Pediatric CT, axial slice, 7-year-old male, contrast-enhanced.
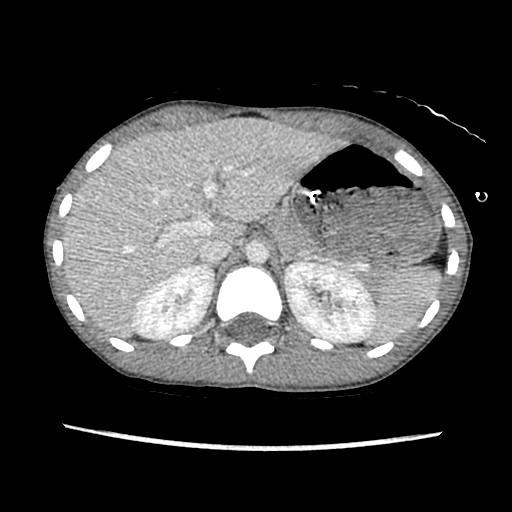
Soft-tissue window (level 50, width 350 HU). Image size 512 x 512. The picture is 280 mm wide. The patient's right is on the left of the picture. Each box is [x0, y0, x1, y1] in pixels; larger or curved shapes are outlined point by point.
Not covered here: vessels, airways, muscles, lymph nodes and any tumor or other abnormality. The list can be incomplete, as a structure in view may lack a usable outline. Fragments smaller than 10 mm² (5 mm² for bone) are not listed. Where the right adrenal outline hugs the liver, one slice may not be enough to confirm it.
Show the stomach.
Outline 351,141 364,143 385,154 416,179 431,197 439,216 440,233 434,250 426,258 392,267 350,263 321,251 301,232 291,208 294,184 317,160.
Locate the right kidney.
Outline 192,265 209,266 214,276 211,299 200,322 183,333 162,339 137,334 132,327 132,313 143,293 170,274.
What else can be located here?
- Liver: outline 234,118 270,120 335,136 343,141 309,164 277,201 248,227 231,236 218,235 204,240 197,247 193,260 149,283 131,310 130,336 120,337 104,329 80,305 65,270 65,228 78,191 118,147 134,138 174,126
- Spinal canal: [231, 315, 267, 344]
- Pancreas: outline 276,210 282,210 290,216 299,233 314,250 313,253 300,253 295,251 283,243 276,236 269,221 270,215; outline 361,270 382,270 385,272 381,279 377,292 374,296 365,282 359,277 358,273
- Left kidney: outline 295,262 318,262 334,266 348,272 365,286 373,301 376,318 375,327 367,339 353,343 332,342 316,337 303,328 290,307 284,283 286,268
- Spleen: outline 412,266 428,266 440,272 439,287 434,297 419,318 405,331 388,341 367,344 366,342 374,334 378,324 378,296 386,275 392,270
- Bones: [52, 240, 62, 264]; [59, 194, 72, 216]; [67, 295, 84, 320]; outline 107,144 110,146 109,154 95,169 88,171 86,169 86,164 89,159 101,147; [110, 337, 133, 351]; [171, 334, 190, 346]; outline 246,267 260,269 275,284 281,301 281,309 277,318 269,319 254,311 243,311 226,320 219,316 216,307 222,283 228,274; outline 264,341 273,346 273,350 269,353 260,355 255,360 250,372 247,370 244,361 238,355 231,354 226,351 227,347 231,343 239,343 247,348 251,348; [311, 338, 331, 349]; [367, 342, 393, 357]; outline 400,150 411,156 418,163 422,170 420,175 411,172 395,158 396,154; [419, 300, 439, 326]; [441, 205, 454, 226]; [447, 250, 459, 274]
- Skin surface: outline 174,99 258,107 338,108 371,118 411,143 454,192 472,238 471,262 463,294 439,333 385,379 366,387 332,392 280,393 244,388 159,385 122,375 95,355 69,327 50,289 43,251 48,209 64,177 96,140 144,108